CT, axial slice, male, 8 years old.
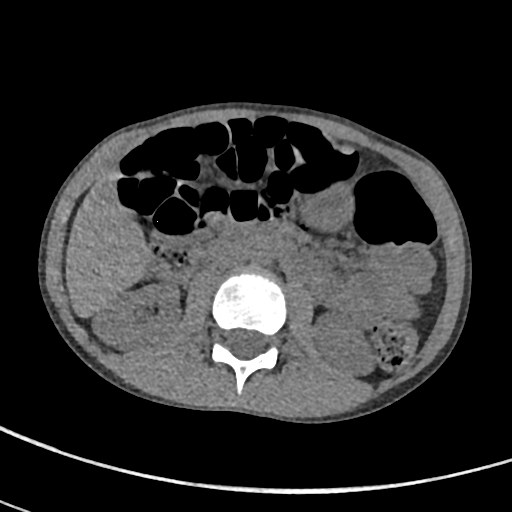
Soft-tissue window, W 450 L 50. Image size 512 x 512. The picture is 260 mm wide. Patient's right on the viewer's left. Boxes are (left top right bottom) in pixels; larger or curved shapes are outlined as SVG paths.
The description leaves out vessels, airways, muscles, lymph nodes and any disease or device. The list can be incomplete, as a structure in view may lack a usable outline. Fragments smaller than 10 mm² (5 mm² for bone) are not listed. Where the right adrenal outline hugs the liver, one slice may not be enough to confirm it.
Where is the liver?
Outline M108 170L114 177L117 205L145 244L148 268L136 282L80 318L72 310L66 288V245L80 206Z.
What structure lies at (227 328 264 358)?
Spinal canal.
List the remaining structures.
- Stomach: (296 182 352 232)
- Small intestine: outline M258 113L287 116L355 142L361 149V165L352 178L299 201L295 200L290 173L270 168L256 187L229 188L230 220L237 224L284 221L311 238L353 241L371 248H428L436 259V269L431 278V289L416 296L422 309L417 319L379 320L362 331L342 313L324 309L305 285L279 269L262 263L201 267L203 245L215 235V229L178 195L168 196L155 208L145 235L121 209L113 170L122 154L143 136L173 125Z
- Large intestine: outline M173 195L184 200L202 220L209 222L214 234L203 243L197 268L184 286L170 279L141 284L139 282L150 269L148 236L152 215L164 200Z; outline M272 169H279L289 174L294 191L295 214L298 221L309 230V233H305L288 221L281 219L247 222L232 220L229 212L230 190L233 188L255 189L263 176Z; outline M385 166L403 170L433 210L440 227V237L434 246L374 247L363 244L355 236L352 228L355 214L352 183L361 173Z; (368 321 419 373)
- Right kidney: outline M161 281L173 282L179 290L181 311L172 329L158 340L128 351L114 349L98 338L91 322L102 308L126 291Z
- Left kidney: outline M330 312L339 314L351 322L366 340L375 357V366L370 373L364 375L348 373L325 357L318 349L314 338V323L320 316Z
- Bones: outline M216 345L223 347L239 360H251L271 349L276 350L277 356L273 366L261 367L254 370L247 376L243 384L239 388L235 370L229 364L222 361H216L212 357V353Z; outline M242 274H253L265 278L281 291L285 304V318L275 332L263 333L245 327L224 328L218 324L213 314L216 295L227 280Z
- Skin surface: outline M230 102L302 108L346 118L423 155L438 169L451 189L465 223L471 254L467 314L460 335L442 364L420 385L393 403L361 417L329 423H296L232 411L165 405L129 393L101 377L77 356L54 325L40 290L38 255L46 216L71 171L93 147L121 128L186 108Z